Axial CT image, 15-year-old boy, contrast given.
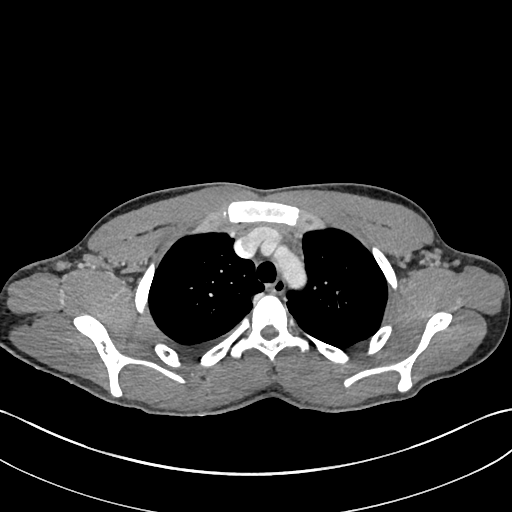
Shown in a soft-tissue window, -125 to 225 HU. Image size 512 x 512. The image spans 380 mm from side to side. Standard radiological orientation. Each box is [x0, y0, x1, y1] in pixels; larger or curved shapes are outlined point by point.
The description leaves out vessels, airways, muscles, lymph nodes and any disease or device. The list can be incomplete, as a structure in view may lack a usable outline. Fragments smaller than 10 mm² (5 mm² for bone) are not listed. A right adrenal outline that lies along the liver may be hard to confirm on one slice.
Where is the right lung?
Outline 212,233 226,234 232,240 234,254 252,262 256,279 263,288 249,297 250,309 230,329 204,341 181,343 167,335 154,320 148,301 150,287 162,259 181,238; 49.3 cm².
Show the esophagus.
Outline 279,276 281,276 284,282 283,291 280,293 268,291 266,287 272,286 277,281; 1.1 cm².
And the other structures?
- Spinal canal: outline 266,325 272,325 276,330 276,335 272,339 265,339 262,336 261,331 263,327
- Left lung: outline 331,228 353,237 373,257 387,286 387,299 376,331 345,347 337,347 305,331 287,305 291,292 304,293 308,286 304,235; 46.0 cm²
- Bones: outline 82,315 89,315 96,319 105,328 114,347 123,356 133,360 151,362 178,375 183,381 180,382 159,370 142,363 127,363 122,366 118,372 117,381 121,390 121,395 115,396 110,390 108,369 97,348 92,340 82,333 74,324 74,319; outline 151,265 153,265 154,268 153,276 149,285 147,298 143,310 140,312 137,309 135,303 136,291 140,281; outline 158,344 167,346 173,350 177,356 179,365 172,366 161,359 155,350; outline 245,319 247,320 249,325 230,344 224,356 209,366 203,365 201,362 202,357 212,348 229,337 242,324; outline 238,201 273,202 292,206 298,209 298,216 296,222 293,225 283,222 271,221 233,222 229,218 228,207 232,202; outline 265,296 273,296 278,299 285,310 287,331 293,337 305,341 307,343 307,348 303,350 299,345 286,345 280,349 272,359 256,347 246,348 238,356 232,355 232,348 241,340 246,340 249,337 252,331 254,308 with a hole 268,323 271,323 279,331 279,335 269,341 263,339 259,334 260,330; outline 309,336 339,349 347,357 347,359 344,362 335,362 329,359 319,351 316,344; outline 439,312 450,314 452,317 451,320 445,328 438,330 433,334 426,347 415,358 410,369 411,385 409,388 403,391 398,389 401,374 395,369 387,369 363,376 355,380 348,386 344,384 347,379 360,372 375,368 392,366 409,357 417,349 429,319 434,314; outline 384,326 389,326 391,328 390,334 384,344 377,351 370,353 369,349 371,339; outline 374,248 376,248 384,256 391,266 396,279 395,287 393,287 388,281 384,272 374,257
- Skin surface: outline 213,182 261,189 356,183 404,196 427,215 447,244 491,261 506,277 510,284 511,312 510,322 500,342 474,366 434,381 400,401 351,411 327,412 305,409 269,397 211,415 163,415 111,403 1,349 0,290 18,270 68,250 103,216 133,198 158,190